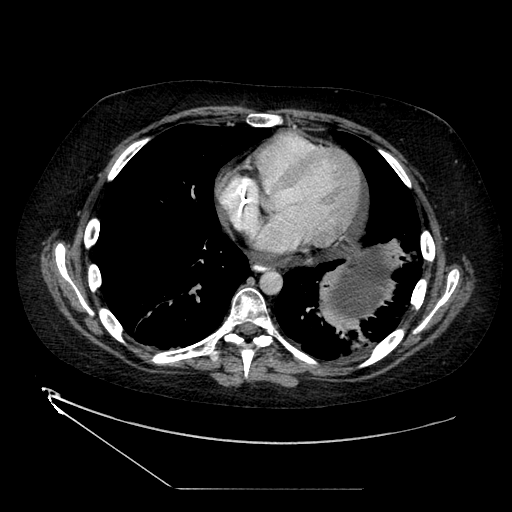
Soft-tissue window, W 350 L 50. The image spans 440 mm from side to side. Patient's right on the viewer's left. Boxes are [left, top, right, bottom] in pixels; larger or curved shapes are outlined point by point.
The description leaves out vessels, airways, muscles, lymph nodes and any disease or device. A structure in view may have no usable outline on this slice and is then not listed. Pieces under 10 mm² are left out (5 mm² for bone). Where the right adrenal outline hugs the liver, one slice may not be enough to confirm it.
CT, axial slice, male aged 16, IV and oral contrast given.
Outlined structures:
| Label | Position |
|---|---|
| Spinal canal | [241, 321, 257, 333] |
| Right lung | outline 181,124 266,128 269,132 225,162 213,178 213,206 221,232 247,259 249,274 233,292 222,319 210,333 193,343 170,345 165,349 135,339 112,312 102,291 96,248 102,202 110,184 149,142 with a hole 192,183 195,185 195,200 189,195 with a hole 198,281 202,285 198,292 199,304 186,293 with a hole 171,297 175,299 169,307 165,303 160,304 148,318 135,326 153,305 |
| Left lung | outline 335,261 336,265 324,271 315,281 317,285 316,304 307,305 304,314 302,313 299,317 303,320 309,315 316,316 320,325 323,327 325,324 332,328 334,335 343,343 343,349 336,357 323,359 305,351 298,339 286,334 278,322 274,305 284,286 284,275 287,272 298,268 315,268 319,264; outline 337,132 346,132 368,144 391,167 409,191 419,219 418,248 405,249 402,241 395,236 386,241 367,242 370,237 368,226 372,207 370,186 362,166 335,137; outline 405,265 418,266 421,270 421,274 415,282 413,288 408,291 410,294 409,300 402,304 404,309 392,316 397,321 395,327 382,339 377,340 373,337 374,334 372,331 370,329 364,330 362,325 371,318 377,318 378,311 382,307 388,308 390,306 396,295 396,289 399,283 394,278 394,275 |
| Heart | outline 286,128 344,149 354,160 360,176 360,201 350,226 334,244 310,255 267,255 248,250 229,229 218,202 217,188 223,171 258,143 |
| Esophagus | [251, 263, 269, 271] |
| Skeleton | outline 59,243 62,244 65,248 64,263 67,274 81,294 88,307 93,312 92,315 82,306 71,284 63,278 59,272 55,261 55,248; [84, 219, 99, 247]; [88, 264, 101, 291]; outline 102,309 108,310 120,324 122,328 120,335 123,341 116,339 101,322 99,312; outline 147,138 147,141 127,160 116,175 113,178 109,179 108,174 120,155 133,143; outline 244,288 253,288 260,294 265,306 270,310 268,317 275,331 290,345 310,357 314,363 309,364 296,357 274,333 271,336 272,341 268,345 261,346 254,343 253,339 255,337 269,336 270,334 264,327 249,320 237,323 228,332 242,338 244,344 226,341 222,335 213,348 217,357 215,360 208,353 175,362 159,364 153,361 159,353 191,346 216,332 229,317 234,298; [241, 349, 253, 376]; [246, 112, 281, 126]; outline 396,330 401,330 403,332 402,338 397,345 382,358 368,365 360,366 371,356 375,347; outline 379,150 382,150 389,154 397,161 408,177 411,183 410,186 408,186 402,180; [411, 279, 426, 308]; outline 452,270 456,270 459,274 455,288 448,299 435,311 426,325 419,331 414,333 414,330 429,315 445,293 447,277; [420, 231, 435, 260] |
| Outer skin contour | outline 173,80 346,88 401,100 443,119 457,133 481,175 503,241 503,273 497,307 485,335 469,358 445,377 419,387 366,401 293,411 222,407 141,393 88,375 58,358 33,330 18,291 14,251 26,202 59,144 92,105 115,92 |